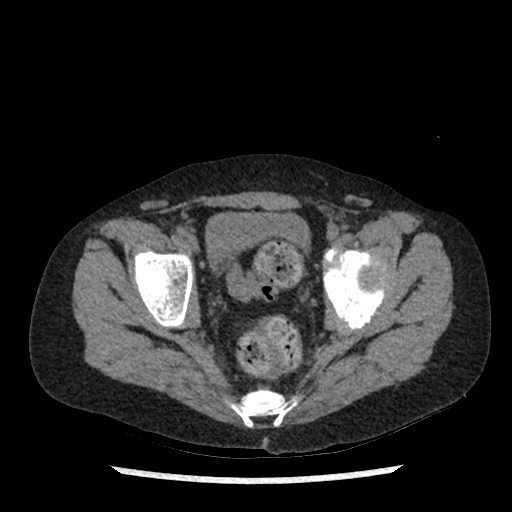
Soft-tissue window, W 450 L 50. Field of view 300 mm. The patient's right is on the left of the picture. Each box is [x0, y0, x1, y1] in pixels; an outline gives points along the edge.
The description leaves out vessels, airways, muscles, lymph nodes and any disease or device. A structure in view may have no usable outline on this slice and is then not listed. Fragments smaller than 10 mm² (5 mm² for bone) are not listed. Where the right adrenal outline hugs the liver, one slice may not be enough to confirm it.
Axial CT, 10 y, male.
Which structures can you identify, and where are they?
Bladder: outline 224,212 297,214 306,222 309,229 309,251 305,254 298,246 283,238 268,237 247,249 235,252 223,271 216,274 206,255 205,228 213,215
Large bowel: outline 270,240 285,241 302,254 304,265 298,284 292,288 281,290 277,297 270,302 262,298 254,298 244,303 232,298 225,282 225,273 231,260 236,258 244,272 250,268 255,252
Rectum: outline 270,314 283,316 296,326 301,336 302,354 295,369 274,379 263,380 251,376 241,367 236,356 236,345 249,321
Bone: outline 144,252 184,255 189,260 191,290 185,314 178,325 160,323 150,312 140,294 136,282 136,257; outline 261,390 265,390 279,395 282,398 284,405 288,409 278,424 275,423 277,418 277,415 275,413 265,412 252,415 249,418 251,423 248,425 244,422 240,414 235,409 235,407 239,408 242,405 244,398 247,395; outline 347,251 366,253 369,256 369,262 357,272 359,287 365,292 380,290 383,293 380,303 368,321 360,327 354,328 337,313 324,283 326,273 340,265 340,257; [326, 250, 334, 260]
Body surface (skin): outline 246,154 288,154 325,162 381,182 423,206 454,217 467,229 485,269 491,332 483,369 459,400 444,410 377,439 309,453 273,454 175,441 70,407 42,387 30,360 30,319 44,269 63,237 106,204 174,170